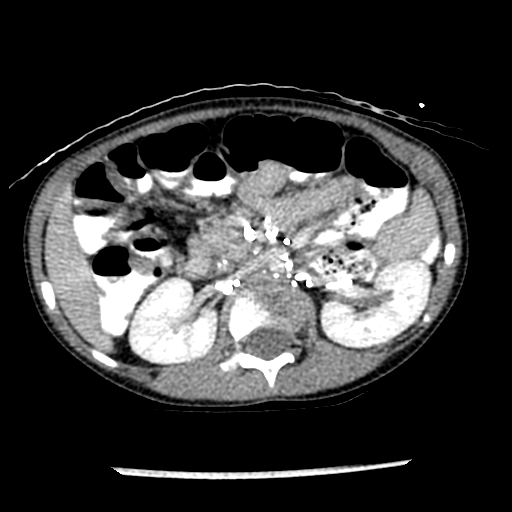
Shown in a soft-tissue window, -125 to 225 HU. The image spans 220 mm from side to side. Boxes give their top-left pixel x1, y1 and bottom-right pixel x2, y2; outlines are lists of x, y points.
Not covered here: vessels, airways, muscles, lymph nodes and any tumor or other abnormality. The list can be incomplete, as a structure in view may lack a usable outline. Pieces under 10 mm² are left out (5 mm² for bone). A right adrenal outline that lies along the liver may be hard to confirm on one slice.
Transverse CT slice, male aged 4, IV and oral contrast given.
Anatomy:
Liver: outline [68, 188, 71, 189, 71, 221, 97, 288, 101, 326, 111, 342, 111, 349, 90, 343, 76, 330, 56, 297, 46, 269, 45, 241, 48, 225, 54, 207]. The large intestine is at outline [246, 107, 298, 109, 359, 122, 381, 136, 405, 161, 411, 176, 407, 210, 388, 217, 373, 235, 370, 249, 377, 259, 374, 278, 370, 282, 341, 278, 315, 286, 307, 271, 296, 272, 293, 262, 296, 234, 317, 217, 354, 201, 359, 194, 358, 180, 340, 170, 318, 181, 294, 183, 286, 165, 263, 161, 252, 174, 240, 176, 235, 190, 229, 195, 199, 198, 166, 192, 156, 199, 184, 256, 183, 264, 175, 274, 159, 279, 143, 292, 120, 335, 107, 333, 103, 325, 100, 289, 74, 222, 75, 179, 98, 155, 117, 144, 169, 126]. Right kidney at outline [172, 276, 185, 279, 192, 289, 192, 300, 186, 309, 185, 320, 191, 322, 202, 308, 209, 308, 215, 313, 216, 333, 213, 343, 204, 354, 190, 360, 164, 364, 135, 352, 129, 343, 129, 329, 140, 303]. The duodenum is at x1=185 y1=237 x2=213 y2=278. Pancreas: x1=198 y1=216 x2=251 y2=258; outline [343, 176, 352, 177, 355, 180, 357, 193, 340, 205, 311, 215, 302, 221, 295, 228, 294, 232, 285, 232, 279, 229, 273, 218, 263, 209, 262, 203, 264, 201, 277, 196, 315, 188]. Small intestine: outline [267, 163, 274, 164, 286, 169, 288, 172, 288, 178, 284, 186, 266, 197, 260, 203, 259, 211, 255, 211, 240, 199, 237, 191, 242, 179, 254, 176, 258, 173, 262, 166]; x1=421 y1=235 x2=441 y2=263. The spinal canal is at x1=244 y1=328 x2=287 y2=359. The left kidney is at outline [405, 260, 419, 260, 430, 271, 427, 299, 417, 318, 394, 336, 366, 347, 351, 347, 331, 339, 322, 325, 324, 305, 329, 301, 336, 301, 349, 304, 357, 311, 364, 311, 388, 301, 392, 293, 376, 289, 374, 282, 384, 268]. Bones at x1=41 y1=282 x2=54 y2=308; x1=93 y1=350 x2=116 y2=366; outline [286, 352, 290, 353, 294, 359, 291, 362, 285, 363, 278, 369, 272, 386, 269, 384, 263, 372, 257, 368, 243, 367, 238, 362, 235, 363, 234, 367, 230, 366, 226, 370, 224, 370, 220, 366, 221, 364, 227, 362, 236, 354, 239, 353, 249, 354, 260, 359, 269, 361]; outline [248, 295, 248, 300, 252, 300, 255, 305, 257, 304, 259, 306, 259, 310, 267, 312, 265, 320, 268, 321, 266, 323, 263, 321, 260, 325, 256, 326, 244, 336, 236, 340, 230, 331, 229, 325, 231, 310, 236, 303, 236, 299, 247, 298]; x1=444 y1=244 x2=454 y2=264. Skin surface at outline [297, 93, 320, 96, 396, 123, 427, 142, 449, 168, 459, 190, 466, 219, 467, 265, 455, 301, 426, 342, 388, 374, 351, 392, 314, 401, 242, 407, 184, 407, 151, 401, 108, 381, 67, 351, 42, 320, 32, 298, 24, 266, 25, 219, 34, 192, 48, 170, 86, 143, 171, 107, 218, 96].